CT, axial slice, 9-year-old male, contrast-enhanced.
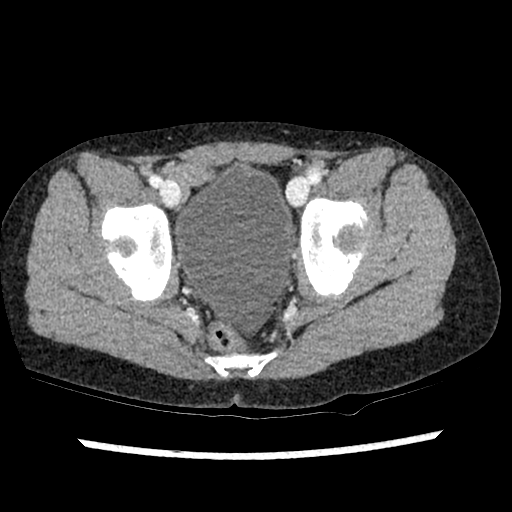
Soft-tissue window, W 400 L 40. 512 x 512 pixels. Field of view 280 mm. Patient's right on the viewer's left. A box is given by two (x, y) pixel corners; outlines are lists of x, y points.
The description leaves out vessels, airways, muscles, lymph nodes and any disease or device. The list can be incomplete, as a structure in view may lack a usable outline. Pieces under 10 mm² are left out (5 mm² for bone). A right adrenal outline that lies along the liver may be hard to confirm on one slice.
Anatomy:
Small intestine: outline (172, 160) (180, 160) (203, 167) (226, 167) (230, 166) (237, 160) (246, 165) (229, 167) (204, 184) (194, 187) (189, 192) (187, 200) (183, 202) (180, 185) (174, 179) (166, 177) (160, 174) (158, 171) (158, 168) (160, 166)
Urinary bladder: outline (236, 167) (258, 170) (272, 179) (283, 198) (291, 225) (291, 253) (283, 288) (272, 302) (250, 311) (219, 309) (202, 300) (182, 270) (175, 241) (176, 220) (184, 206) (214, 179)
Rectum: outline (215, 320) (224, 321) (234, 326) (247, 341) (249, 347) (243, 351) (233, 353) (217, 353) (212, 351) (207, 344) (206, 329) (209, 324)
Bones: outline (146, 204) (158, 208) (165, 215) (171, 243) (171, 262) (169, 277) (162, 292) (153, 299) (140, 300) (133, 296) (131, 288) (119, 277) (108, 259) (110, 252) (129, 257) (137, 249) (137, 244) (127, 236) (120, 236) (111, 241) (104, 238) (102, 223) (106, 212) (111, 208) (131, 208); outline (272, 353) (275, 353) (275, 356) (270, 359) (256, 375) (253, 376) (248, 373) (251, 369) (249, 366) (226, 367) (225, 370) (227, 374) (222, 375) (210, 363) (206, 361) (207, 358) (230, 357) (235, 355) (264, 356); outline (316, 198) (336, 202) (356, 202) (366, 216) (361, 226) (355, 223) (345, 224) (332, 237) (333, 245) (343, 254) (359, 252) (362, 255) (346, 288) (338, 294) (318, 293) (310, 282) (304, 266) (301, 249) (302, 216) (306, 206)
Skin surface: outline (221, 121) (269, 121) (326, 130) (370, 132) (395, 140) (443, 170) (459, 187) (475, 213) (497, 270) (500, 309) (495, 328) (485, 344) (450, 367) (405, 387) (382, 393) (349, 395) (317, 407) (286, 411) (157, 405) (83, 388) (31, 369) (18, 349) (1, 299) (1, 217) (22, 185) (42, 165) (88, 140) (182, 124)